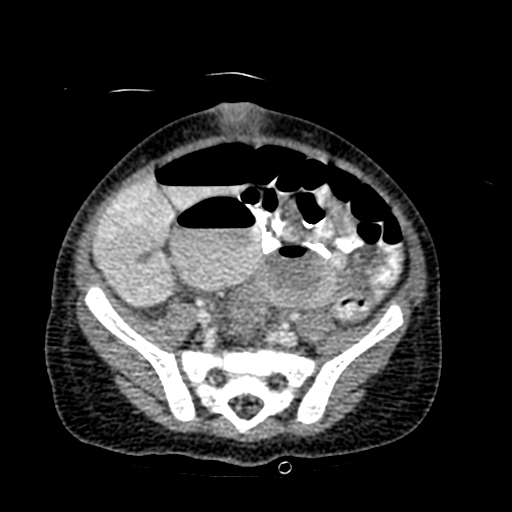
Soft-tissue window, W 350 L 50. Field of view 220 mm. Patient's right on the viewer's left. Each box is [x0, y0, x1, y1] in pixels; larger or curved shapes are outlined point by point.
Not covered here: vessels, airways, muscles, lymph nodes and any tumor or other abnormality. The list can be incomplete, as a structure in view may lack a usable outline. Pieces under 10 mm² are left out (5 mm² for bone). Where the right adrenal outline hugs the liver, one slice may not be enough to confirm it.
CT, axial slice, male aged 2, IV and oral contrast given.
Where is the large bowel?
Outline 223,141 249,144 256,153 251,180 239,193 238,199 258,224 262,253 265,255 284,245 296,244 325,258 337,276 335,295 327,305 309,309 278,306 261,287 244,280 215,290 183,285 153,307 136,308 123,301 96,268 90,252 91,243 112,198 122,188 143,178 167,160.
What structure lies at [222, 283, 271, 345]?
Rectum.
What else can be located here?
Small bowel: outline 259,144 290,147 345,168 376,190 393,210 405,243 403,270 392,289 365,319 349,323 332,315 330,307 338,292 339,276 333,263 323,254 298,242 285,242 264,251 260,224 239,197 252,183
Bone: outline 93,287 102,291 114,311 131,329 160,350 173,354 181,380 193,405 194,414 191,419 182,420 175,416 161,380 151,363 134,347 109,330 90,309 85,298; outline 262,350 293,354 311,360 314,363 313,370 298,386 291,386 288,378 280,371 256,375 270,392 279,394 290,388 292,397 285,407 240,431 222,413 214,411 212,405 206,405 202,401 198,387 205,384 219,390 232,379 246,374 230,372 215,365 205,372 200,382 195,382 183,368 182,354 201,352 223,359 229,353 257,353 with a hole 242,392 257,395 264,401 263,408 249,421 237,417 227,405 231,397; outline 393,305 396,305 401,312 401,324 357,355 342,370 333,384 321,415 315,421 304,423 299,420 298,411 302,401 314,384 322,367 358,343 380,322
Body surface (skin): outline 227,102 264,106 338,134 372,159 405,193 423,219 433,240 439,265 441,370 427,413 402,438 349,455 238,467 177,456 130,456 108,451 77,437 58,414 46,370 44,342 54,267 74,215 103,176 148,135 178,118